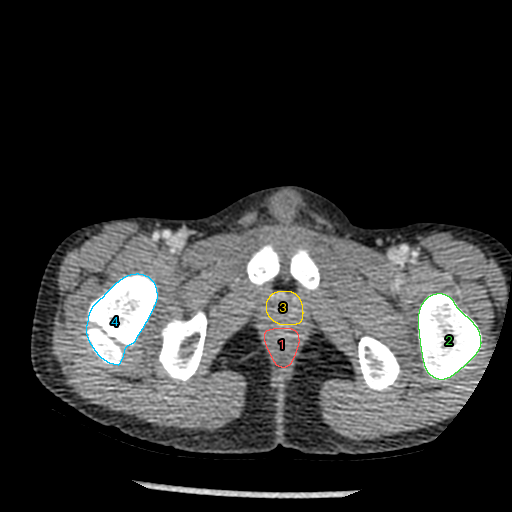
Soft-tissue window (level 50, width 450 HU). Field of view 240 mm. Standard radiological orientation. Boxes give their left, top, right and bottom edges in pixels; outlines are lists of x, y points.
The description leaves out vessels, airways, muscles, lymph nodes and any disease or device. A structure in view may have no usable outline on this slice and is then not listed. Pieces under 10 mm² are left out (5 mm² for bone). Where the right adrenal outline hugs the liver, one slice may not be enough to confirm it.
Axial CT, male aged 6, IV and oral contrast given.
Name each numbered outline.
1: rectum
2: left proximal femur
3: prostate
4: right proximal femur
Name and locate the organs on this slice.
- Right proximal femur: outline (136, 273) (148, 276) (154, 282) (157, 299) (135, 341) (125, 348) (120, 363) (118, 365) (109, 363) (97, 354) (88, 340) (86, 334) (88, 315) (92, 306) (116, 282)
- Rectum: left=264, top=328, right=299, bottom=367
- Prostate: left=266, top=291, right=303, bottom=324
- Left proximal femur: outline (436, 293) (445, 294) (453, 300) (477, 327) (481, 342) (476, 354) (457, 372) (444, 379) (435, 378) (427, 372) (422, 358) (418, 329) (420, 306) (428, 296)
- Other bones: left=159, top=312, right=207, bottom=380; left=247, top=246, right=279, bottom=284; left=290, top=250, right=319, bottom=289; left=358, top=337, right=399, bottom=390
- Skin surface: outline (280, 186) (314, 192) (362, 226) (390, 228) (417, 223) (450, 224) (483, 232) (510, 248) (510, 302) (490, 357) (465, 402) (434, 437) (405, 449) (359, 455) (318, 455) (290, 450) (253, 454) (189, 452) (142, 441) (97, 423) (63, 403) (44, 386) (34, 370) (31, 357) (34, 311) (48, 262) (67, 237) (91, 224) (120, 218) (198, 218) (254, 192)